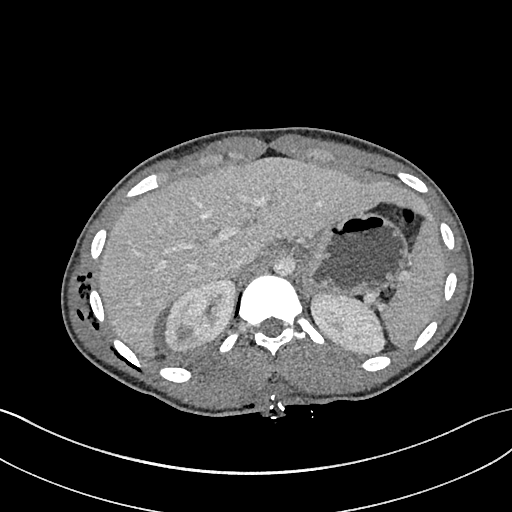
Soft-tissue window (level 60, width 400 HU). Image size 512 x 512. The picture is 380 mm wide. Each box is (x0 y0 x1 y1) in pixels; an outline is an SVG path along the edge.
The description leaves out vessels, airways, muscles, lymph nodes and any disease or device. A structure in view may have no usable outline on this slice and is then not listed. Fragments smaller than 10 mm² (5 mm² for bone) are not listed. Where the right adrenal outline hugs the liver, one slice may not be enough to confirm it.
Axial CT image, male aged 15, with contrast.
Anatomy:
Vertebral canal: outline M270 317H276L282 323V331L280 335L276 337H269L262 332L263 321Z
Liver: outline M270 157L344 171L363 182L382 180L396 184L420 197L429 212L422 215L408 205L379 202L344 215L310 235L274 241L239 268L176 294L162 308L153 325V354L143 355L136 351L110 322L100 288L102 254L116 221L140 198L176 179Z
Spleen: outline M427 219L435 225L443 253L444 273L441 294L427 324L408 344L400 346L390 337L383 315L412 268L414 246Z
Stomach: outline M363 213H375L387 218L403 234L408 252L400 271L387 285L370 292L340 293L314 287L308 277V263L317 236L334 222Z
Large bowel: outline M402 207L411 208L417 215V223L409 231H404L399 224L398 211Z
Left adrenal: outline M302 268L305 272V276L308 283L314 291V293L309 297L308 302H306L305 300V292L301 281Z
Right kidney: outline M217 280H231L235 284L233 310L226 326L214 339L202 345L179 352L171 350L164 340L166 317L171 305L190 288Z
Left kidney: outline M320 292L349 296L365 304L375 314L381 326L384 337V346L381 350L370 355L354 353L327 338L311 314V299Z
Bone: outline M93 291H95L98 294L102 303L104 317L101 321L93 312L90 304V294Z; outline M100 230L105 231V241L99 255L96 258H94L91 254V244L95 235Z; outline M115 340H119L131 350L140 364L138 366L128 360L116 349L114 345Z; outline M151 175H154L156 177L157 187L132 196H129L127 194L134 186Z; outline M166 367L183 368L190 373V376L186 381H171L163 377L160 373V371Z; outline M232 334L237 335L233 345L227 351L222 352L220 350V346L226 338Z; outline M264 275L280 277L286 280L294 289L301 306V311L294 317L291 324H287L282 319L272 315L258 324H250L240 316L241 300L245 289L253 280Z; outline M302 318L307 320L323 338L322 343L315 342L307 332L304 333L305 335L303 337H297L293 335L288 342H285L280 345L273 354L265 346L256 343L255 335L258 332L262 333L269 338L277 337L286 328H290L294 332L299 334L301 333L303 329L298 321Z; outline M378 356L387 357L390 361L389 363L385 367L375 371H369L363 367L365 361L372 357Z; outline M400 173H405L416 177L425 185L427 190L421 192L408 185L400 178L398 175Z; outline M432 322L436 323V328L432 336L422 346L417 349H414V346L420 334Z; outline M443 223L448 226L453 234L454 245L451 249L445 244L441 234L440 226Z; outline M451 273H453L456 277V285L450 298L446 299L444 293L445 282L447 277Z
Body surface (skin): outline M292 127L340 132L386 148L420 169L446 197L469 244L473 281L465 314L441 350L411 375L381 393L334 405H294L278 417L251 411L221 416L183 411L126 385L87 359L72 341L64 322L62 283L82 230L111 189L148 158L188 140L229 130Z